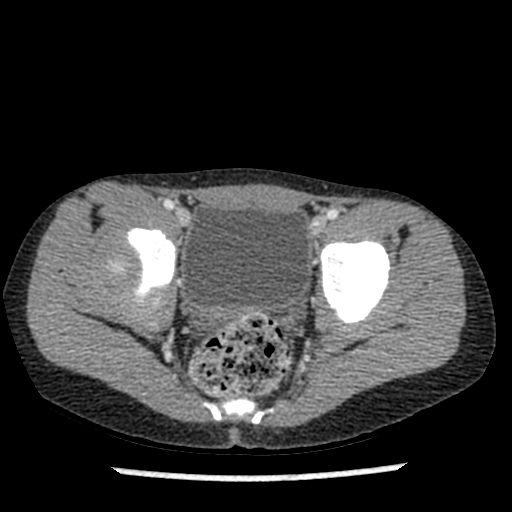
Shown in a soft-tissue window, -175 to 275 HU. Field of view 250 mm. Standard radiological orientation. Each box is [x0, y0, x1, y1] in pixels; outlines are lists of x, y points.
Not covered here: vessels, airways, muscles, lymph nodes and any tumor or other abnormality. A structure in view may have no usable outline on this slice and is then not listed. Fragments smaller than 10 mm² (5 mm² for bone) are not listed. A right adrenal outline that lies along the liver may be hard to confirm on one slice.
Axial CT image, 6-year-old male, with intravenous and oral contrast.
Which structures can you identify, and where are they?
[{"structure": "large intestine", "location": ["[275, 315, 294, 329]"]},
{"structure": "urinary bladder", "location": ["outline 201,204 281,214 304,211 308,217 310,262 308,280 301,292 284,305 233,307 196,300 184,280 183,258 192,220"]},
{"structure": "rectum", "location": ["outline 248,316 271,322 283,334 288,352 285,377 272,390 260,395 226,398 206,394 188,371 191,354 210,334"]},
{"structure": "bones", "location": ["outline 134,228 160,230 175,248 174,270 169,282 159,286 155,285 143,294 139,291 143,277 142,261 139,257 140,253 128,240 128,233", "[204, 403, 221, 420]", "[223, 399, 254, 415]", "[251, 412, 263, 423]", "outline 365,240 378,243 387,254 388,282 378,302 363,319 345,322 338,316 336,309 330,306 324,294 321,252 331,243 357,243"]},
{"structure": "skin surface", "location": ["outline 233,167 271,169 396,192 415,200 445,221 474,254 493,306 495,339 487,363 477,379 452,397 375,431 324,445 279,450 198,449 161,444 112,431 48,400 24,363 1,296 4,280 18,248 37,217 64,194 99,178"]}]